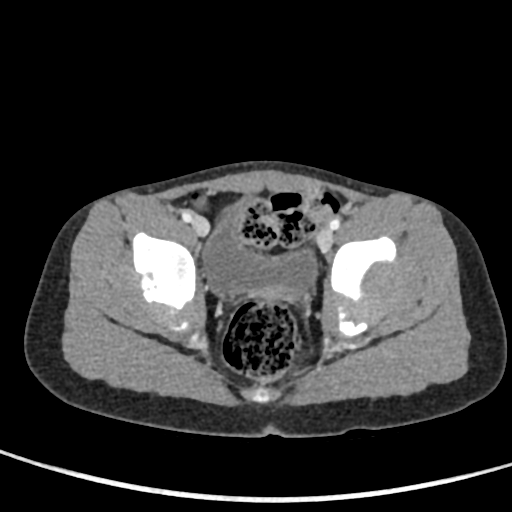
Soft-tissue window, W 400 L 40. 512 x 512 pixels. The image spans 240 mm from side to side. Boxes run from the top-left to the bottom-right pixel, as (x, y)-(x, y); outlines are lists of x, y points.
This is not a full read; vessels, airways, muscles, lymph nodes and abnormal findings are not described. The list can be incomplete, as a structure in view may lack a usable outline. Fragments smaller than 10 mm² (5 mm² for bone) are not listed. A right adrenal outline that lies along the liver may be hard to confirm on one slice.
Pediatric CT, axial slice, 5-year-old female, with contrast.
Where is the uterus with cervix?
At (248, 288)-(286, 298).
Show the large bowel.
At (186, 190)-(211, 214); outline (326, 188) (339, 198) (341, 209) (314, 234) (307, 245) (294, 252) (267, 259) (255, 258) (246, 251) (240, 238) (239, 223) (245, 206) (254, 196) (266, 198) (275, 191) (294, 191) (314, 197).
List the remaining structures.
Bladder: outline (242, 197) (247, 199) (240, 211) (237, 233) (246, 254) (255, 260) (270, 261) (309, 251) (317, 265) (315, 281) (309, 288) (301, 290) (269, 285) (237, 294) (221, 294) (212, 289) (203, 265) (202, 248) (223, 210)
Rectum: outline (253, 299) (272, 299) (286, 304) (299, 332) (299, 349) (289, 371) (269, 384) (256, 383) (236, 375) (226, 367) (219, 355) (220, 341) (231, 313) (241, 303)
Bone: outline (141, 232) (153, 238) (179, 244) (191, 256) (194, 265) (195, 288) (191, 299) (181, 308) (178, 309) (153, 300) (149, 302) (144, 297) (141, 285) (143, 275) (136, 271) (133, 255) (133, 239); outline (381, 237) (387, 237) (393, 242) (395, 246) (393, 259) (390, 261) (374, 261) (367, 268) (360, 280) (360, 296) (356, 300) (336, 291) (331, 284) (331, 272) (338, 250) (350, 242) (376, 240); (339, 313)-(366, 335)
Body surface (skin): outline (257, 160) (304, 164) (409, 192) (454, 214) (467, 227) (479, 247) (510, 339) (509, 361) (491, 392) (462, 410) (427, 421) (304, 438) (221, 437) (170, 431) (84, 411) (51, 394) (28, 364) (24, 333) (46, 258) (65, 223) (90, 202) (118, 190) (224, 164)